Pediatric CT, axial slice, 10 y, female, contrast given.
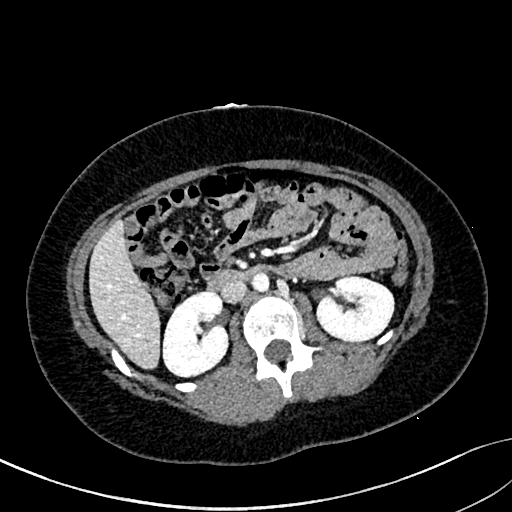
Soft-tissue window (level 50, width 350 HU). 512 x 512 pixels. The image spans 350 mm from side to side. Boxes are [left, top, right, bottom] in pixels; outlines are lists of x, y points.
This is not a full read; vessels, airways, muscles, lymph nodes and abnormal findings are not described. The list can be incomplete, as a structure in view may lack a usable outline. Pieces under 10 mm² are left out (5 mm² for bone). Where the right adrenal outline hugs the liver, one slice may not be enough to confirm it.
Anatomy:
| Label | Position |
|---|---|
| Spinal canal | [265, 339, 290, 362] |
| Liver | outline 118,220 121,220 129,265 151,296 159,317 159,358 152,369 137,365 125,354 104,330 92,305 89,288 92,253 100,238 |
| Gallbladder | [123, 216, 137, 234] |
| Duodenum | outline 259,264 262,264 266,267 253,274 248,280 230,278 227,279 217,291 207,289 207,285 209,282 221,272 244,271 |
| Small intestine | outline 191,183 195,184 199,192 199,199 195,206 191,208 179,207 164,221 150,227 143,237 143,249 147,255 161,252 163,245 160,229 166,227 176,230 183,223 185,227 183,237 190,244 195,257 193,266 182,267 169,260 157,266 134,265 128,255 125,237 132,236 139,230 139,222 135,214 136,208 154,201 160,195 167,194 174,187 184,187; outline 292,179 301,187 310,182 319,182 326,187 344,186 381,206 392,222 396,240 395,263 371,271 344,273 329,280 283,276 272,271 268,266 295,260 323,245 331,247 342,257 354,256 365,250 364,247 345,245 329,236 335,208 326,202 317,208 318,214 305,232 256,241 230,255 218,272 204,280 198,266 214,259 212,252 226,234 222,217 226,203 244,189 247,181 256,187 264,180 283,184 |
| Large intestine | [138, 264, 189, 313]; outline 242,171 258,171 262,174 262,177 260,181 255,185 247,178 244,181 243,187 236,194 229,198 223,204 221,209 211,207 204,202 202,193 198,187 198,182 202,178 209,175 228,175; [392, 229, 409, 287] |
| Right kidney | outline 203,291 217,294 222,306 219,313 203,315 198,320 196,336 201,338 214,324 219,324 228,337 227,349 223,358 208,370 191,377 181,377 172,373 164,363 163,338 166,325 179,304 191,295 |
| Left kidney | outline 351,275 367,278 385,286 391,291 394,299 394,310 388,324 378,335 366,341 353,342 335,337 320,325 316,317 317,306 327,295 331,295 344,306 353,308 356,305 355,297 336,286 339,279 |
| Bones | [112, 350, 131, 375]; [176, 383, 195, 391]; outline 266,297 279,298 287,302 296,313 300,341 305,346 317,348 311,353 311,366 302,371 295,371 291,375 289,381 291,395 289,397 284,395 282,387 274,377 261,379 256,377 258,357 244,334 243,324 247,313 254,304 with a hole 275,337 286,339 291,344 294,358 288,362 284,373 263,356 264,348; [378, 331, 392, 343] |
| Skin surface | outline 226,104 284,106 337,118 384,143 423,172 452,201 473,236 487,283 485,326 471,361 452,387 422,411 390,427 249,467 156,463 124,451 95,434 53,390 40,368 30,338 26,313 28,271 54,208 73,181 98,155 126,136 165,118 |